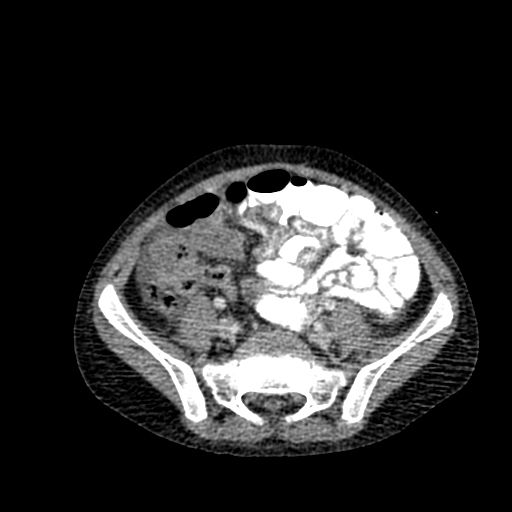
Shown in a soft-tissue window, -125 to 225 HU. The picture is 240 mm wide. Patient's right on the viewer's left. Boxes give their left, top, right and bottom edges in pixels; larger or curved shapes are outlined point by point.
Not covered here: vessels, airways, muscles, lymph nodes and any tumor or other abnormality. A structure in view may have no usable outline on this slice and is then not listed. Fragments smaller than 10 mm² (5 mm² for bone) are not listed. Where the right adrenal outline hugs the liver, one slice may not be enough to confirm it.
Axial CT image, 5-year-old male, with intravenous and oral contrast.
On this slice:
Small intestine at outline (289, 184) (295, 187) (313, 184) (352, 192) (378, 205) (395, 220) (411, 243) (420, 267) (419, 290) (403, 316) (382, 320) (349, 301) (331, 299) (324, 305) (313, 330) (308, 334) (296, 334) (264, 321) (250, 308) (244, 298) (242, 282) (227, 263) (206, 266) (201, 272) (201, 289) (188, 298) (177, 295) (164, 283) (135, 277) (134, 267) (148, 237) (156, 229) (162, 226) (182, 229) (204, 222) (218, 209) (236, 206) (250, 194) (280, 192). The large intestine is at left=138, top=282, right=177, bottom=315; left=166, top=193, right=218, bottom=226; left=203, top=264, right=238, bottom=302; outline (268, 168) (278, 168) (289, 174) (300, 174) (307, 179) (307, 182) (302, 186) (295, 186) (289, 182) (282, 190) (279, 191) (249, 191) (238, 203) (234, 203) (225, 197) (224, 194) (226, 187) (230, 183) (236, 181) (245, 181) (258, 172). Bones: outline (108, 285) (113, 287) (122, 307) (142, 334) (160, 350) (191, 368) (204, 401) (206, 416) (203, 419) (194, 421) (186, 416) (176, 385) (167, 369) (147, 349) (122, 333) (104, 315) (98, 301); outline (259, 354) (273, 358) (288, 354) (308, 362) (310, 368) (313, 362) (323, 370) (341, 372) (345, 383) (327, 407) (289, 421) (286, 418) (297, 413) (306, 403) (305, 395) (290, 391) (246, 391) (240, 399) (261, 420) (261, 423) (254, 422) (220, 403) (202, 370) (207, 365) (222, 366) (233, 360) (239, 362); outline (440, 293) (446, 297) (451, 306) (451, 321) (440, 330) (420, 341) (412, 339) (411, 341) (414, 345) (396, 357) (376, 380) (361, 418) (349, 423) (342, 417) (343, 405) (360, 370) (385, 357) (404, 342) (424, 320). The skin surface is at outline (246, 143) (315, 145) (336, 150) (361, 162) (389, 182) (419, 211) (463, 276) (478, 330) (478, 351) (473, 371) (455, 394) (391, 437) (364, 447) (319, 455) (243, 457) (212, 453) (169, 441) (128, 421) (100, 401) (81, 375) (74, 352) (74, 314) (86, 275) (106, 241) (152, 191) (180, 169) (214, 150).